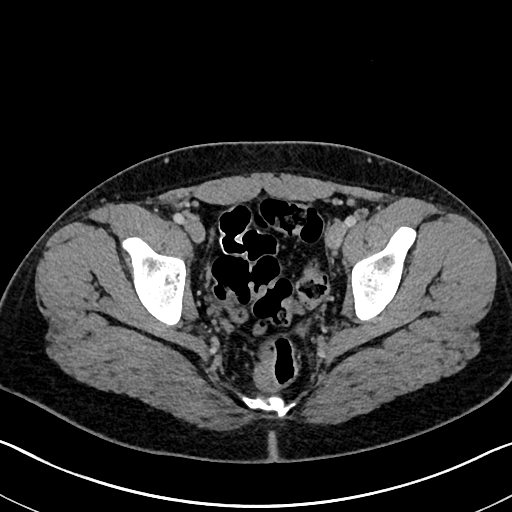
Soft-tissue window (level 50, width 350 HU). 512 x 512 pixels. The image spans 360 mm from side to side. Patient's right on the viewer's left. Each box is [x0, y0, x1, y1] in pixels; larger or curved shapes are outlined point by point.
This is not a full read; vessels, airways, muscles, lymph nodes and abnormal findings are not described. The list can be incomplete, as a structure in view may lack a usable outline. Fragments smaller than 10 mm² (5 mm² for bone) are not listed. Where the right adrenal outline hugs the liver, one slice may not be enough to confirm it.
CT, axial slice, 13-year-old boy, contrast given.
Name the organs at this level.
Large intestine, small intestine and rectum.
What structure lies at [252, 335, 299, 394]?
Rectum.
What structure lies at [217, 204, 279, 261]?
Small intestine.
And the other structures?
- Large intestine: outline 222,254 236,255 250,262 263,255 273,255 287,277 295,276 311,259 318,260 324,266 329,291 311,312 294,313 287,327 272,325 263,334 255,336 249,323 234,323 211,297 213,279 210,266; [253, 196, 325, 245]
- Skeleton: outline 128,238 138,238 157,254 177,258 183,262 185,280 181,312 175,323 169,324 161,321 150,313 140,300 134,284 132,259 123,245 123,242; outline 246,398 250,400 259,399 267,405 270,403 271,398 278,398 287,408 287,410 284,414 280,415 274,409 251,407 246,403; outline 401,227 412,229 415,237 405,254 395,293 381,311 369,319 361,319 356,314 354,305 352,270 360,261 380,252
- Outer skin contour: outline 280,140 340,144 403,164 447,189 485,223 511,260 509,386 477,409 415,437 349,455 291,463 216,463 133,451 87,433 0,389 1,291 28,251 68,207 118,172 171,150 214,142